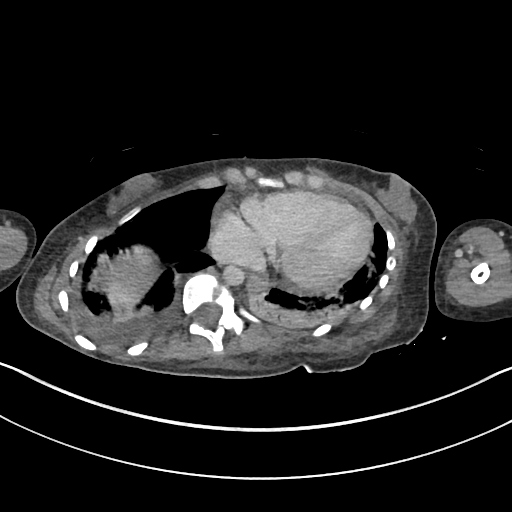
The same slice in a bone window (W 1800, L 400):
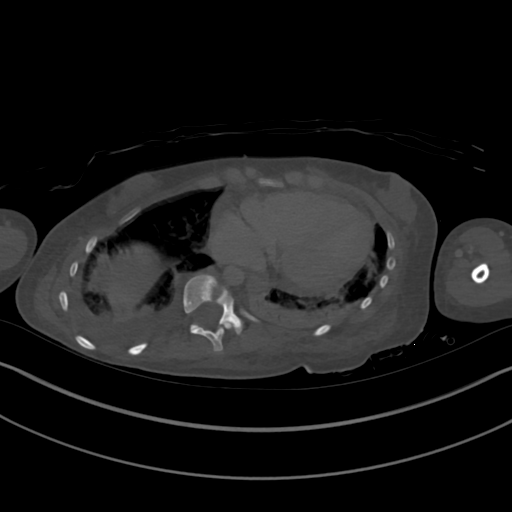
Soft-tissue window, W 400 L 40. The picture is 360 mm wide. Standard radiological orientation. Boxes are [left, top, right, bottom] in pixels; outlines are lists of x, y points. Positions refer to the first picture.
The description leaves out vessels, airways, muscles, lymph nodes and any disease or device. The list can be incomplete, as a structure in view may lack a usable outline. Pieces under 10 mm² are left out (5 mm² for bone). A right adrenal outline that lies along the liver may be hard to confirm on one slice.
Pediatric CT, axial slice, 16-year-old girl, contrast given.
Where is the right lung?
Outline 214,189 222,191 211,207 206,237 201,246 193,250 206,254 212,260 209,265 194,271 179,270 176,266 179,262 177,260 165,257 153,246 142,241 116,245 111,250 104,245 111,236 153,204 194,190; outline 166,271 169,271 172,276 168,288 170,294 169,300 165,304 160,303 158,305 155,303 148,302 147,298 149,294 153,290 161,276; 27.3 cm².
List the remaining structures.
- Spinal canal: [194, 303, 221, 327]
- Left lung: outline 362,269 366,272 364,282 366,284 370,281 373,281 374,284 364,297 348,301 345,298 348,291 347,284 354,280 356,278 356,275; [374, 226, 387, 269]; 4.8 cm²
- Heart: outline 244,189 302,189 341,198 359,208 371,221 371,246 356,271 328,295 314,293 265,271 238,265 220,266 208,249 212,213 225,192; 65.4 cm²
- Esophagus: [246, 274, 267, 292]; 1.7 cm²
- Right breast: outline 140,174 151,175 156,179 160,180 162,183 156,191 128,205 115,216 109,217 106,214 106,205 109,196 111,194 117,196 119,195 124,187 124,183; 5.8 cm²
- Left breast: outline 391,174 400,177 410,187 410,195 414,200 416,206 415,219 412,223 405,223 397,219 388,211 372,191 372,187 374,184 380,189 386,191 390,187; 6.3 cm²
- Liver: [102, 252, 155, 308]; 11.1 cm²
- Bones: [58, 291, 68, 310]; [70, 262, 77, 276]; [75, 335, 95, 349]; [85, 236, 97, 252]; [128, 343, 146, 355]; [183, 274, 217, 313]; outline 222,288 226,289 228,294 233,299 233,312 241,320 242,327 239,333 237,333 232,327 225,327 223,329 223,333 221,336 222,348 219,351 215,351 212,342 203,335 192,333 190,331 190,326 192,324 196,324 205,330 209,330 214,333 218,329 220,326 219,320 222,315 223,308 220,304 216,302 216,299 222,292; [242, 311, 257, 321]; [260, 179, 276, 185]; [314, 324, 330, 335]; [360, 297, 371, 309]; [380, 275, 387, 287]; [387, 232, 394, 248]; [387, 258, 395, 269]; [470, 263, 489, 284]
- Skin surface: outline 294,156 338,160 395,174 412,185 429,204 435,217 437,240 428,269 427,317 419,333 409,342 375,353 356,367 344,371 319,373 300,366 277,375 247,379 168,375 107,363 78,353 30,326 20,313 14,293 0,288 1,209 20,214 43,235 95,197 144,172 218,158; outline 482,218 511,225 511,316 495,321 455,319 442,313 435,301 439,254 455,228